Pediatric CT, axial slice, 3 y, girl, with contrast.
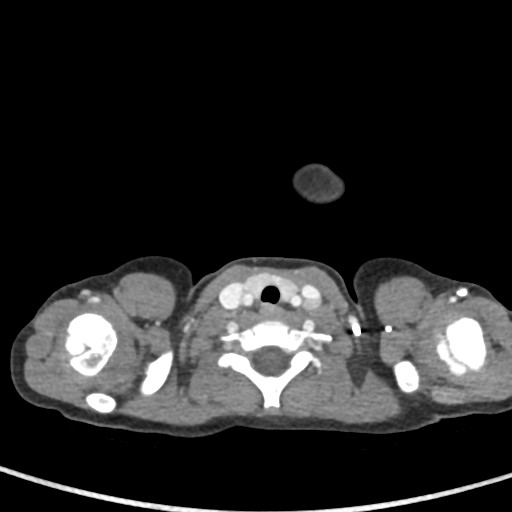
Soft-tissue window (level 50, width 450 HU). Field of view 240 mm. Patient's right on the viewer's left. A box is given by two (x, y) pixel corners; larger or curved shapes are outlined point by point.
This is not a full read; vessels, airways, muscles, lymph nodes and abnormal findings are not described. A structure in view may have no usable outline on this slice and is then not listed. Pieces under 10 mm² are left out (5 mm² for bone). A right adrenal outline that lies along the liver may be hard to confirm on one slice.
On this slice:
Spinal canal: outline (270, 346) (277, 347) (283, 350) (288, 357) (287, 368) (278, 375) (264, 374) (258, 371) (252, 362) (254, 353) (257, 350) (260, 348). Esophagus at (259, 305)-(283, 319). Bones at outline (85, 313) (101, 316) (111, 325) (116, 337) (115, 347) (107, 361) (93, 375) (84, 375) (70, 364) (73, 356) (65, 345) (69, 335) (68, 327) (70, 322); (86, 393)-(115, 412); outline (168, 352) (171, 353) (171, 363) (166, 378) (159, 388) (154, 392) (150, 394) (145, 394) (142, 391) (142, 385) (147, 376) (146, 372) (149, 365); outline (300, 351) (309, 352) (317, 359) (319, 365) (316, 365) (312, 360) (310, 360) (304, 368) (291, 378) (279, 393) (279, 405) (277, 407) (271, 405) (268, 407) (264, 406) (264, 396) (261, 390) (245, 374) (235, 370) (230, 365) (221, 366) (218, 363) (219, 359) (224, 354) (235, 353) (245, 357) (251, 368) (260, 375) (276, 378) (290, 368) (292, 358); outline (263, 322) (280, 322) (287, 327) (287, 331) (289, 333) (291, 330) (297, 330) (306, 333) (311, 332) (315, 334) (325, 334) (330, 336) (331, 339) (328, 341) (319, 340) (307, 336) (295, 350) (290, 351) (273, 344) (263, 345) (253, 350) (245, 350) (238, 339) (229, 341) (222, 339) (223, 336) (227, 336) (231, 331) (240, 335) (246, 330) (251, 329); outline (403, 361) (409, 362) (414, 367) (418, 376) (417, 387) (411, 391) (405, 391) (402, 389) (396, 377) (395, 366); outline (464, 317) (474, 320) (479, 325) (485, 346) (485, 355) (483, 363) (478, 369) (471, 369) (467, 366) (463, 373) (456, 374) (440, 357) (437, 346) (440, 340) (446, 335) (447, 327). The skin surface is at outline (146, 256) (163, 256) (180, 262) (194, 281) (242, 258) (305, 258) (336, 271) (353, 298) (356, 296) (353, 285) (356, 272) (363, 264) (376, 258) (407, 260) (437, 274) (479, 286) (511, 309) (510, 411) (459, 417) (413, 431) (385, 435) (239, 427) (203, 437) (171, 437) (95, 427) (25, 399) (12, 378) (10, 357) (16, 337) (36, 311) (57, 290).